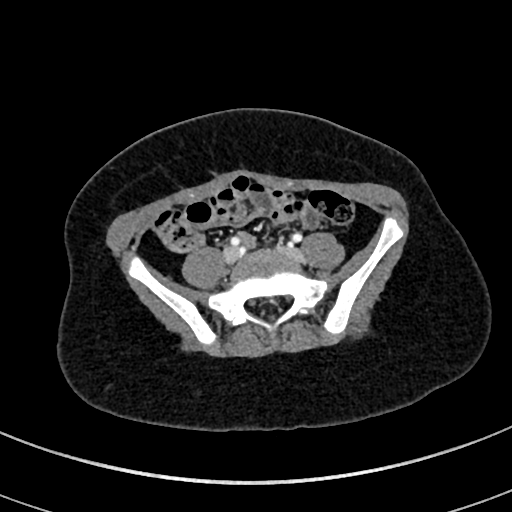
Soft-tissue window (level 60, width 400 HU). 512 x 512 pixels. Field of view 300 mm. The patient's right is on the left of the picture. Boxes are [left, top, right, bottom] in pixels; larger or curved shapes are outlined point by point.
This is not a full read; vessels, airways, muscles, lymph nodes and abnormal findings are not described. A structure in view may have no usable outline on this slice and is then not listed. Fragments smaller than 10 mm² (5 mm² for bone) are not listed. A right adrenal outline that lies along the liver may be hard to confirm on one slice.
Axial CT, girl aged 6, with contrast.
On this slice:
Large bowel: outline 169,207 177,208 182,212 180,221 185,227 193,231 201,232 205,235 206,243 204,245 188,252 177,253 171,251 163,244 153,231 151,224 154,218 160,212; [306, 188, 355, 225]. Small bowel: outline 238,174 248,176 255,183 285,190 298,199 304,199 319,216 318,227 314,230 304,229 298,218 274,226 268,217 257,217 240,228 256,239 255,247 248,248 237,235 236,228 218,226 195,230 182,222 187,204 218,192. Bone at outline 134,258 139,259 148,272 164,287 185,298 194,305 201,318 215,335 213,341 210,343 200,341 189,324 172,307 144,283 130,275 129,270 131,262; outline 282,272 297,274 326,284 322,296 312,307 305,307 305,313 297,311 278,323 278,320 292,306 294,297 291,294 260,295 248,298 243,303 243,308 249,316 269,327 250,319 235,325 226,319 221,312 211,307 208,302 211,296 229,291 240,281 252,278 267,279; outline 388,218 395,220 402,235 385,251 365,279 353,301 344,328 337,333 332,333 324,324 336,303 341,285 353,275 373,253 380,239 384,223. The body surface (skin) is at outline 234,108 274,108 318,116 394,148 420,170 443,211 465,240 489,291 492,311 489,337 480,357 465,374 418,402 385,415 345,425 288,431 192,431 148,425 101,411 85,402 71,388 58,363 56,334 68,285 64,227 75,197 106,162 147,134 195,116.